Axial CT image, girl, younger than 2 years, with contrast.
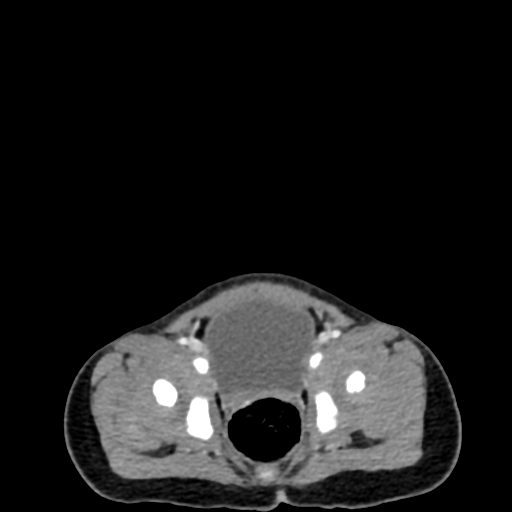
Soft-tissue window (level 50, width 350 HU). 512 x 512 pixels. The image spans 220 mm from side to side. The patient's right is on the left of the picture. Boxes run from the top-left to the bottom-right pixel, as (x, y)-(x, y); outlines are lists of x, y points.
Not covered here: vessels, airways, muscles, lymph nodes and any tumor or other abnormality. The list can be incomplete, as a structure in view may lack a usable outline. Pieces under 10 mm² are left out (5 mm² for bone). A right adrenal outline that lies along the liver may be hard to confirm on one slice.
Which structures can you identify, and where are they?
[{"structure": "right femoral head", "location": ["outline (158, 378) (167, 380) (174, 387) (177, 393) (177, 397) (173, 405) (167, 406) (156, 401) (152, 392) (152, 386)"]},
{"structure": "urinary bladder", "location": ["outline (257, 293) (303, 309) (313, 319) (313, 340) (300, 393) (270, 387) (221, 393) (216, 385) (206, 345) (208, 323) (229, 304)"]},
{"structure": "rectum", "location": ["outline (266, 395) (282, 396) (292, 400) (301, 410) (304, 422) (303, 436) (297, 449) (288, 459) (274, 466) (254, 465) (243, 459) (229, 444) (224, 432) (226, 418) (235, 407)"]},
{"structure": "uterus and cervix", "location": ["(227, 389)-(288, 408)"]},
{"structure": "left femoral head", "location": ["(345, 370)-(365, 393)"]},
{"structure": "other bones", "location": ["outline (196, 397) (205, 399) (207, 402) (207, 411) (212, 432) (206, 439) (192, 435) (187, 430) (187, 416) (190, 409) (190, 404) (192, 400)", "(194, 358)-(207, 373)", "(310, 353)-(321, 367)", "outline (321, 392) (325, 392) (329, 395) (336, 408) (336, 413) (333, 417) (335, 420) (335, 426) (323, 432) (317, 425) (318, 414) (316, 396)"]},
{"structure": "outer skin contour", "location": ["outline (248, 272) (279, 272) (310, 281) (365, 312) (410, 332) (435, 355) (455, 395) (461, 420) (461, 445) (457, 459) (451, 472) (436, 487) (414, 497) (356, 510) (281, 503) (273, 510) (239, 511) (162, 502) (117, 502) (95, 491) (82, 478) (64, 439) (64, 408) (72, 383) (84, 363) (105, 344) (164, 314) (199, 290)"]}]